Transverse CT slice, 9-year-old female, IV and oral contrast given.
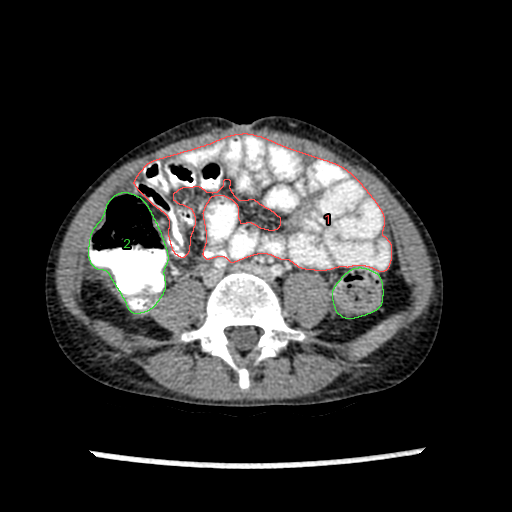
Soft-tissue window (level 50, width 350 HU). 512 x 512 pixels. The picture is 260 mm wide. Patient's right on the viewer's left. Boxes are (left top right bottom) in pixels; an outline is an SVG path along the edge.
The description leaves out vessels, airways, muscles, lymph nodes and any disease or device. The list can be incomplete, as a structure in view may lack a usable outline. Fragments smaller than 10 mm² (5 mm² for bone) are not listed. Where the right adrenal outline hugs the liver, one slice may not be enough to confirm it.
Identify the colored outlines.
1: small intestine
2: large intestine
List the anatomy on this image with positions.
- Small intestine: outline M242 133L261 136L335 163L350 172L383 213L382 234L391 244L388 268L378 271L364 265H353L326 270L305 269L288 259L266 253L234 262L223 256L206 259L202 254L206 242L202 213L211 196L224 195L232 199L238 206L241 223L251 222L269 230L280 224L278 216L253 199L238 200L229 188L228 179L223 181L217 192H206L194 186L183 187L173 194V199L191 208L195 216L188 253L184 257L175 254L168 236L169 220L137 189L133 183L136 176L153 160Z
- Large intestine: outline M121 192L134 194L146 203L161 232L168 255L163 272V294L152 308L140 313L128 309L109 274L95 268L88 257L93 228L101 219L108 201Z; outline M358 267L369 269L379 275L383 289L382 302L376 310L370 313L354 318H345L335 310L332 300V290L345 273Z
- Bones: outline M233 273H244L263 280L277 300L285 325L300 332L297 339L289 340L280 346L274 351V355L259 359L262 348L258 343L265 333L264 329L254 324L226 326L223 329L227 340L225 346L235 367L204 349L199 337L182 339L183 334L196 331L205 323L207 308L214 298L216 287L222 279Z; (239 369 249 388)
- Skin surface: outline M270 116L302 120L349 145L391 181L424 224L439 259L443 298L437 334L422 363L407 378L381 391L315 405L264 407H209L180 403L121 391L86 375L58 345L46 307L48 256L69 210L116 160L173 126L203 117L245 122Z